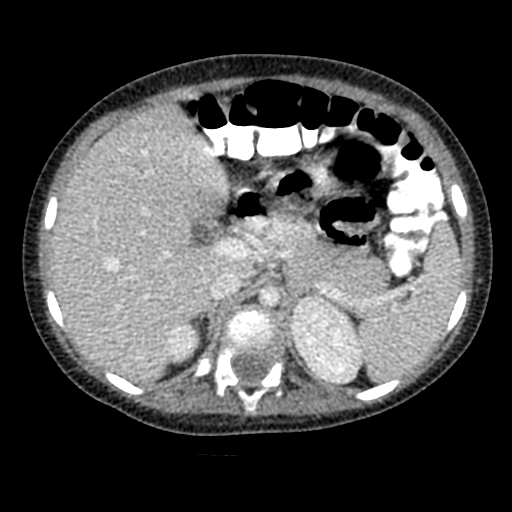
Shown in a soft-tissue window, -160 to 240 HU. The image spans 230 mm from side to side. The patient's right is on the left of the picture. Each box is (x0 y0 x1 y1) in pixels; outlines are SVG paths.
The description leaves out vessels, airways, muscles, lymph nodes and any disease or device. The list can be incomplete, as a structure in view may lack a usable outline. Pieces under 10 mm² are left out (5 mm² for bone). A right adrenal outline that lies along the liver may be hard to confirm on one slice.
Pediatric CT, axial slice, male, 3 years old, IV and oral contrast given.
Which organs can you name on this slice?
Spinal canal, liver, gallbladder, spleen, stomach, pancreas, duodenum, small intestine, large intestine, right adrenal gland, right kidney and left kidney.
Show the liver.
Outline M159 106L176 109L221 164L229 185V204L221 224L214 228L204 222H196L190 226L191 237L197 243L211 247L216 242V234L225 232L242 239L251 254L244 273L221 272L208 283L212 302L208 308L169 329L165 338V374L159 381L143 384L91 362L73 344L64 326L63 311L52 283L51 233L68 180L91 147L112 127Z.
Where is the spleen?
Outline M443 222L449 224L455 238L462 274L447 326L433 347L405 373L390 381L374 382L366 371L358 323L384 316L407 299L422 273L435 229Z.
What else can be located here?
Spinal canal: (232 353 268 381)
Gallbladder: (192 224 213 245)
Stomach: outline M348 137L369 140L383 150L386 166L377 178L349 189L325 193L302 214L279 209L266 198V184L275 173L289 166L319 161L335 144Z
Pancreas: outline M277 214H293L300 217L309 225L313 236L328 246L378 260L389 274L387 287L378 294L357 295L323 276L306 270L287 250L262 237L267 221Z
Duodenum: (227 186 271 227)
Small intestine: outline M355 188L369 190L385 208L386 223L377 240L378 254L343 249L326 243L317 235L308 221L309 213L323 197Z
Large intestine: outline M264 77L332 90L378 108L405 123L435 160L449 219L435 222L421 259L405 277L396 274L380 244L388 226L389 213L384 196L390 187L388 153L381 144L368 137L346 134L307 147L295 155L243 161L215 155L182 112V104L188 98L235 88Z
Right adrenal gland: (199 312 213 340)
Right kidney: (166 324 200 364)
Left kidney: outline M307 296L327 300L353 322L362 355L361 368L353 380L336 384L323 379L305 365L296 349L292 338L291 315L297 303Z
Bones: (45 197 57 228); (47 292 62 325); (106 373 141 394); (196 358 209 375); outline M226 349H233V352L229 359L230 367L237 378V383L247 396H252L264 387L262 381L270 372L273 366L277 363L281 366L279 376V389L281 391V394L277 395L274 389H270L267 393H262L255 402L254 408L251 410L247 409L246 401L236 392L231 385H227L224 388L222 395L219 394L216 371L218 359Z; (228 310 270 345); (357 380 398 400); (448 292 465 329); (451 185 466 216)
Skin surface: outline M227 54L314 56L355 64L387 76L416 93L441 116L475 169L487 203L492 240L491 283L483 317L471 342L454 364L425 389L395 407L358 421L312 431L232 436L173 433L133 419L79 388L54 361L34 326L22 274L24 226L36 181L55 146L87 110L117 88L169 66Z